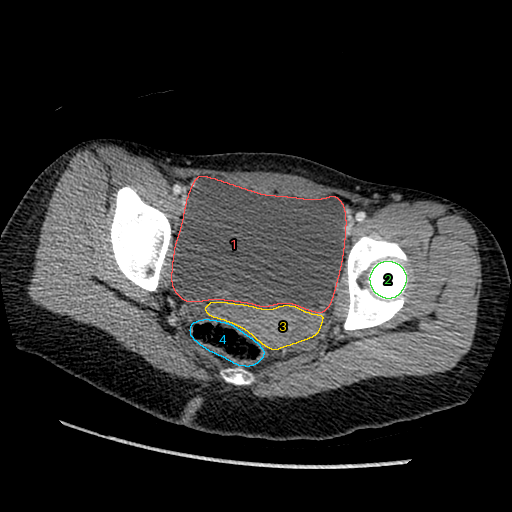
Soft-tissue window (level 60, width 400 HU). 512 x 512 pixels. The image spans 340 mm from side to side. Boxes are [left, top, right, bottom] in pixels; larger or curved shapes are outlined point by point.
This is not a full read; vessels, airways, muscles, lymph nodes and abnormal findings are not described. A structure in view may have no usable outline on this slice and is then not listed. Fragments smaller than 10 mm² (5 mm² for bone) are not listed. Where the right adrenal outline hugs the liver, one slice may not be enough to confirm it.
Axial CT image, 16-year-old girl, contrast-enhanced.
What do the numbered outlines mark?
1: urinary bladder
2: left femoral head
3: uterus and cervix
4: rectum
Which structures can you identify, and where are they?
- Urinary bladder: outline 198,176 215,178 266,195 304,199 335,196 341,201 346,220 343,255 333,297 324,311 315,312 291,303 259,306 223,299 186,301 175,292 171,281 174,247 188,193
- Rectum: outline 203,319 216,320 233,325 260,345 264,351 263,357 257,363 245,366 233,363 209,351 193,339 189,330 193,322
- Uterus and cervix: outline 210,302 243,304 262,309 289,305 312,314 321,315 323,318 318,332 312,337 278,349 271,349 243,328 209,315 205,307
- Left femoral head: outline 383,261 392,261 399,264 406,274 405,285 401,292 395,297 382,297 375,293 370,285 369,277 373,268 378,263
- Other bones: outline 126,187 132,189 144,203 161,212 169,223 169,243 157,285 152,290 144,289 129,279 114,257 111,226 117,195; outline 233,367 238,367 246,370 251,374 251,379 247,383 234,383 224,379 221,375 222,371; outline 363,237 396,244 405,255 405,258 398,263 392,260 378,262 368,277 369,285 375,294 385,299 395,298 399,295 403,304 388,320 378,325 347,329 344,325 350,305 348,257 354,245
- Outer skin contour: outline 99,138 125,140 179,154 288,154 361,180 427,192 469,211 493,235 510,268 510,296 501,326 487,363 469,395 450,409 420,419 357,431 328,441 259,441 212,435 162,421 23,350 14,338 1,296 1,229 35,179 53,161 74,146